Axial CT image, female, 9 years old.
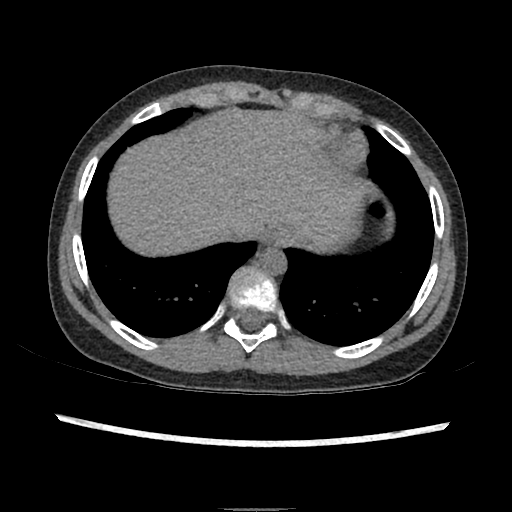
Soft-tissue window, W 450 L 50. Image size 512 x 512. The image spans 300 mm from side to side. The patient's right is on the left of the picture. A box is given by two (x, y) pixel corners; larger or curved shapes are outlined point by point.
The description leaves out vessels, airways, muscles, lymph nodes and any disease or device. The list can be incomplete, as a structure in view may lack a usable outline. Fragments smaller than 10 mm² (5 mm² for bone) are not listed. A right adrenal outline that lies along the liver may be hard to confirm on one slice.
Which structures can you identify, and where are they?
[{"structure": "right lung", "location": ["outline (177, 108) (188, 108) (191, 114) (162, 133) (152, 133) (127, 145) (107, 172) (103, 196) (111, 232) (126, 250) (142, 258) (171, 258) (219, 244) (244, 242) (253, 242) (255, 250) (231, 273) (223, 296) (208, 319) (184, 333) (154, 337) (123, 323) (98, 294) (86, 264) (82, 219) (84, 200) (102, 157) (133, 126)"]},
{"structure": "liver", "location": ["outline (227, 109) (280, 111) (307, 119) (304, 138) (317, 162) (332, 173) (357, 177) (364, 186) (359, 235) (335, 251) (326, 251) (306, 241) (286, 223) (274, 221) (253, 236) (233, 237) (169, 255) (148, 256) (128, 247) (116, 233) (108, 207) (110, 178) (119, 159) (141, 142)"]},
{"structure": "spinal canal", "location": ["(240, 307)-(262, 330)"]},
{"structure": "esophagus", "location": ["(261, 224)-(287, 243)"]},
{"structure": "left lung", "location": ["outline (366, 128) (373, 129) (400, 152) (419, 179) (427, 195) (433, 221) (431, 258) (413, 300) (396, 321) (368, 339) (348, 345) (333, 345) (313, 339) (295, 326) (280, 300) (280, 287) (290, 264) (287, 254) (290, 248) (319, 258) (358, 260) (396, 237) (398, 212) (392, 198) (371, 177) (368, 165) (370, 141)"]},
{"structure": "heart", "location": ["outline (326, 120) (350, 124) (364, 134) (367, 141) (367, 155) (359, 170) (354, 172) (333, 171) (324, 166) (311, 151) (306, 139) (306, 128) (311, 123)"]},
{"structure": "large intestine", "location": ["(367, 200)-(387, 219)"]},
{"structure": "skeleton", "location": ["outline (75, 235) (77, 235) (81, 241) (86, 267) (86, 284) (80, 277) (74, 260) (72, 240)", "outline (94, 157) (97, 160) (95, 169) (85, 194) (81, 199) (79, 199) (78, 192) (81, 177) (85, 167) (89, 161)", "outline (112, 321) (117, 321) (121, 323) (150, 342) (154, 343) (156, 346) (151, 349) (143, 349) (134, 345) (122, 337) (112, 327) (110, 323)", "outline (155, 103) (159, 105) (159, 109) (161, 112) (159, 114) (149, 117) (142, 121) (132, 122) (136, 115) (142, 110)", "outline (220, 307) (223, 308) (222, 314) (210, 326) (203, 330) (201, 328) (215, 316)", "outline (231, 319) (234, 321) (239, 331) (243, 334) (258, 334) (269, 324) (272, 324) (275, 327) (276, 333) (275, 335) (261, 341) (252, 350) (248, 352) (234, 337) (225, 331) (225, 324)", "(238, 280)-(275, 310)", "outline (375, 338) (380, 338) (381, 342) (374, 349) (362, 356) (348, 358) (341, 357) (335, 353) (340, 348) (352, 346)", "outline (379, 125) (385, 126) (395, 132) (407, 145) (410, 151) (409, 153) (406, 154) (402, 152) (388, 141) (379, 131)", "outline (434, 264) (437, 266) (437, 274) (432, 288) (420, 307) (412, 315) (410, 315) (420, 288) (430, 268)", "outline (431, 187) (433, 187) (437, 192) (443, 208) (444, 227) (440, 237) (436, 233) (434, 226) (434, 218) (429, 195)"]},
{"structure": "outer skin contour", "location": ["outline (220, 64) (314, 72) (370, 88) (403, 108) (443, 154) (463, 205) (467, 268) (461, 303) (451, 330) (437, 353) (414, 375) (383, 387) (336, 393) (253, 395) (175, 389) (88, 358) (62, 331) (49, 293) (48, 233) (58, 183) (72, 152) (89, 128) (136, 88) (172, 72)"]}]